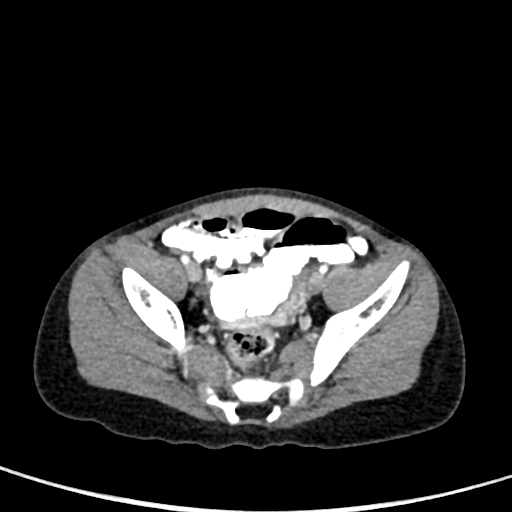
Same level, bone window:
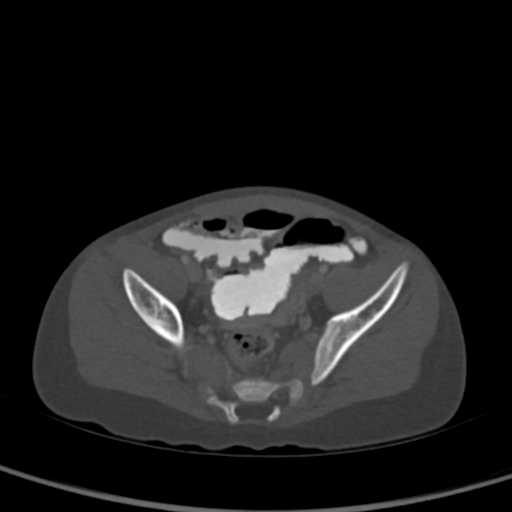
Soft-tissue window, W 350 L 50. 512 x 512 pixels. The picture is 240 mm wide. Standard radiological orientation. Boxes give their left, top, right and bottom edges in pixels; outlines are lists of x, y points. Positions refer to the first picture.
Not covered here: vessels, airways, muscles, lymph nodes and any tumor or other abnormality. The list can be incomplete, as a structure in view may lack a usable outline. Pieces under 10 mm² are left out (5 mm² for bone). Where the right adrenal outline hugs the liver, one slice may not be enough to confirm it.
Pediatric CT, axial slice, female, 3 years old, with contrast.
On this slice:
Large bowel: outline (260, 205) (282, 208) (299, 216) (318, 214) (330, 218) (352, 233) (362, 234) (367, 241) (368, 253) (365, 256) (357, 253) (352, 261) (346, 263) (320, 263) (308, 279) (270, 314) (220, 319) (211, 309) (200, 264) (192, 254) (165, 246) (161, 234) (180, 219); area 30.8 cm². Uterus with cervix at left=225, top=316, right=267, bottom=329. Rectum at outline (256, 326) (264, 326) (269, 330) (274, 341) (274, 345) (272, 349) (256, 361) (249, 371) (244, 371) (237, 367) (228, 357) (227, 342) (234, 331); area 3.4 cm². The bone is at outline (125, 268) (132, 269) (176, 306) (183, 324) (184, 350) (179, 351) (171, 343) (158, 335) (132, 307) (123, 285) (122, 274); left=207, top=395, right=238, bottom=423; outline (245, 379) (260, 379) (280, 384) (280, 386) (264, 400) (245, 401) (237, 395) (232, 387) (234, 384); left=267, top=406, right=280, bottom=421; left=287, top=379, right=302, bottom=402; outline (404, 261) (408, 263) (407, 273) (390, 308) (346, 351) (323, 380) (312, 385) (311, 374) (314, 368) (315, 350) (327, 321) (332, 316) (351, 309) (368, 298). The body surface (skin) is at outline (250, 186) (298, 190) (346, 206) (408, 240) (427, 257) (453, 301) (465, 348) (463, 391) (446, 421) (412, 437) (353, 449) (303, 446) (208, 449) (123, 437) (96, 425) (65, 417) (44, 402) (34, 381) (34, 346) (48, 299) (72, 261) (101, 236) (143, 216) (206, 194).